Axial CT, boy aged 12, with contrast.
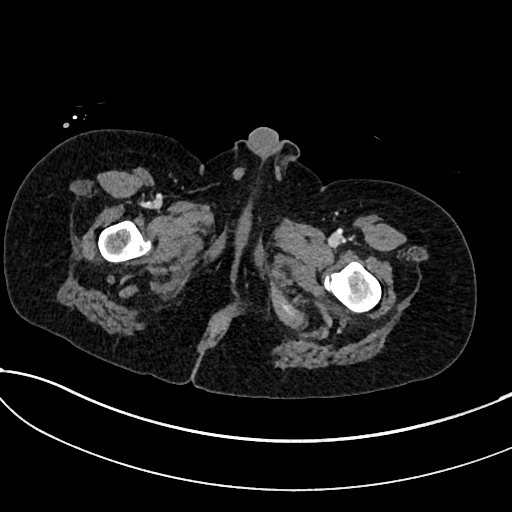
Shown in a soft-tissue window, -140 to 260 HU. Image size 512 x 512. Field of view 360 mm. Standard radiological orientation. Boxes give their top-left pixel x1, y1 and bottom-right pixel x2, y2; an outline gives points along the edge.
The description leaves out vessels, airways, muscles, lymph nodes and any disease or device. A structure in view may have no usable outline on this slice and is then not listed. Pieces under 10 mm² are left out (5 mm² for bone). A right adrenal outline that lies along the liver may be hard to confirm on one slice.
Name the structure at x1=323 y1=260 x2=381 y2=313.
Left proximal femur.
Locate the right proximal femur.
At x1=98 y1=220 x2=152 y2=262.
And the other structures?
- Skin surface: outline [259, 128, 268, 128, 293, 144, 303, 163, 326, 182, 369, 178, 401, 184, 438, 204, 454, 220, 473, 262, 477, 302, 467, 343, 448, 367, 421, 381, 345, 397, 270, 399, 219, 395, 193, 385, 162, 381, 103, 361, 29, 323, 15, 310, 1, 269, 2, 234, 21, 183, 35, 164, 61, 142, 91, 130, 137, 130, 172, 138, 197, 157, 207, 159]